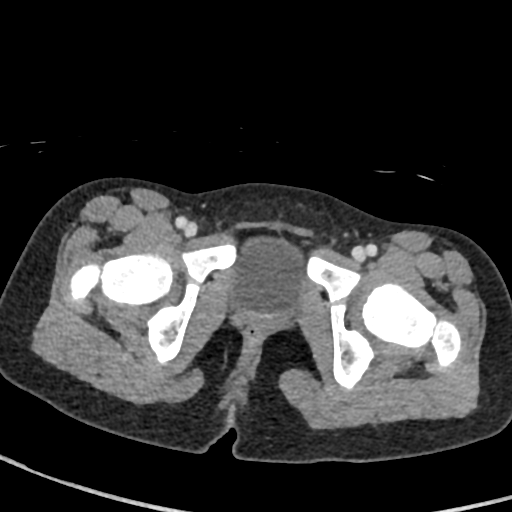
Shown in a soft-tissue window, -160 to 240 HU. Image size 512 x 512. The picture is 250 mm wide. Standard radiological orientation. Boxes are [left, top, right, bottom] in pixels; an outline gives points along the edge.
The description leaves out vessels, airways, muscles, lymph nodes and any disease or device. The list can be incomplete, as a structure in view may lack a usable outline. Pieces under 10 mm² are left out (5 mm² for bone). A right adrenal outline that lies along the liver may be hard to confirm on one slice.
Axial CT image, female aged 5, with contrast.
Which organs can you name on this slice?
Right proximal femur, urinary bladder, uterus and cervix, rectum and left proximal femur.
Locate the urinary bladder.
Outline 252,238 282,240 299,251 303,264 303,290 293,311 277,315 257,314 240,309 232,301 232,274 243,245; 11.6 cm².
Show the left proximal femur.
Outline 384,284 401,287 430,311 436,321 447,321 456,328 459,334 459,349 449,364 444,366 440,364 431,338 423,345 414,347 381,339 366,327 363,320 364,305 372,290; 10.2 cm².
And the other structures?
- Right proximal femur: outline 137,254 158,256 171,268 171,285 161,296 140,303 118,301 103,292 100,279 85,296 75,298 72,295 72,277 80,268 96,264 101,271 107,262; 8.7 cm²
- Uterus and cervix: [243, 315, 276, 326]
- Rectum: [245, 326, 263, 346]
- Other bones: outline 223,245 230,245 234,248 233,262 228,267 211,270 197,284 195,304 189,316 179,350 167,361 160,361 148,338 148,323 163,308 177,306 183,300 187,286 195,281 188,271 184,255; outline 313,257 320,258 340,268 344,268 354,272 359,277 357,282 344,297 337,301 332,301 328,291 321,284 314,281 308,274 308,263; outline 335,304 341,304 344,307 343,325 345,328 360,334 367,341 373,354 359,379 348,388 341,385 334,376 332,307
- Skin surface: outline 110,177 148,180 195,192 247,183 297,186 328,194 382,218 440,226 466,236 488,255 510,286 510,426 463,447 407,459 378,463 263,463 239,457 226,444 189,453 113,435 81,423 1,380 1,285 10,275 40,220 62,196 87,182